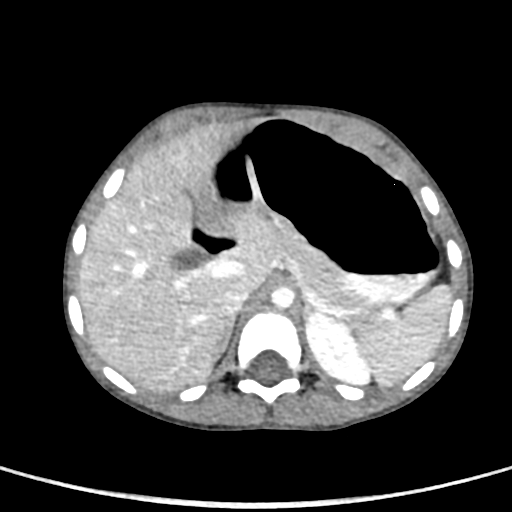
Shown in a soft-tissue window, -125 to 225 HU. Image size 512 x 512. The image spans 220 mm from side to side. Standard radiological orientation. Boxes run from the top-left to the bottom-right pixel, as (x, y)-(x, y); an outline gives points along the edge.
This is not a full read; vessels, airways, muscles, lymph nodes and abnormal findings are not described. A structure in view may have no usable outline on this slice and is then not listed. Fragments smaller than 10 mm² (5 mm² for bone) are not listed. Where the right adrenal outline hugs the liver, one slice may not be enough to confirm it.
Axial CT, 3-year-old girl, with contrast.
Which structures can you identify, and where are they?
[{"structure": "liver", "location": ["outline (254, 116) (263, 117) (231, 138) (208, 166) (195, 197) (186, 242) (169, 253) (167, 266) (176, 274) (186, 274) (234, 250) (240, 244) (235, 226) (253, 209) (267, 216) (276, 227) (273, 259) (261, 284) (246, 297) (237, 311) (229, 313) (208, 377) (197, 385) (176, 392) (147, 390) (104, 361) (94, 351) (88, 337) (79, 299) (79, 270) (90, 226) (99, 210) (117, 194) (131, 164) (144, 150) (202, 124)"], "area": "area 57.6 cm²"},
{"structure": "gallbladder", "location": ["(168, 245)-(211, 273)"], "area": "area 1.6 cm²"},
{"structure": "duodenum", "location": ["outline (195, 222) (206, 231) (213, 234) (225, 235) (235, 232) (238, 240) (236, 246) (215, 257) (212, 257) (205, 249) (189, 240) (189, 235) (192, 226)"], "area": "area 1.8 cm²"},
{"structure": "stomach", "location": ["outline (279, 115) (305, 122) (359, 148) (413, 188) (429, 218) (442, 258) (437, 275) (427, 287) (396, 305) (358, 299) (335, 280) (298, 237) (256, 205) (233, 224) (230, 232) (211, 231) (198, 221) (196, 209) (200, 193) (218, 155) (256, 122)"], "area": "area 49.0 cm²"},
{"structure": "right adrenal", "location": ["outline (233, 313) (235, 313) (235, 316) (227, 346) (220, 357) (214, 362) (214, 358) (226, 338) (230, 318)"]},
{"structure": "vertebral canal", "location": ["(250, 350)-(287, 386)"]},
{"structure": "pancreas", "location": ["outline (281, 232) (290, 234) (349, 296) (381, 306) (380, 318) (373, 322) (355, 322) (350, 325) (345, 320) (345, 317) (350, 314) (348, 312) (334, 309) (320, 302) (308, 288) (295, 264) (276, 252) (276, 239)"], "area": "area 5.2 cm²"},
{"structure": "left adrenal", "location": ["(302, 302)-(311, 321)"]},
{"structure": "left kidney", "location": ["outline (312, 312) (326, 314) (348, 326) (369, 371) (371, 378) (369, 383) (361, 386) (346, 383) (332, 377) (319, 365) (310, 349) (305, 332) (307, 320)"], "area": "area 5.7 cm²"},
{"structure": "spleen", "location": ["outline (439, 284) (447, 284) (451, 289) (451, 302) (439, 350) (395, 385) (386, 390) (381, 389) (362, 352) (355, 326) (383, 322)"], "area": "area 10.6 cm²"},
{"structure": "bone", "location": ["(68, 299)-(82, 330)", "(73, 228)-(85, 251)", "(104, 171)-(122, 196)", "(106, 369)-(132, 391)", "(182, 387)-(203, 400)", "(238, 314)-(299, 366)", "outline (290, 379) (295, 380) (297, 382) (297, 388) (293, 391) (284, 392) (270, 401) (264, 399) (256, 393) (244, 391) (240, 387) (240, 384) (244, 380) (251, 380) (262, 386) (272, 387) (284, 380)", "(339, 385)-(361, 399)", "(406, 364)-(432, 387)", "(422, 189)-(438, 212)", "(448, 243)-(461, 264)", "(450, 302)-(461, 332)"]},
{"structure": "body surface (skin)", "location": ["outline (216, 100) (287, 107) (325, 106) (360, 114) (390, 130) (431, 175) (447, 199) (467, 242) (473, 268) (473, 299) (467, 330) (453, 362) (422, 395) (386, 415) (333, 431) (204, 431) (147, 415) (117, 399) (90, 374) (68, 332) (62, 303) (64, 250) (76, 213) (104, 169) (145, 124) (177, 106)"]}]